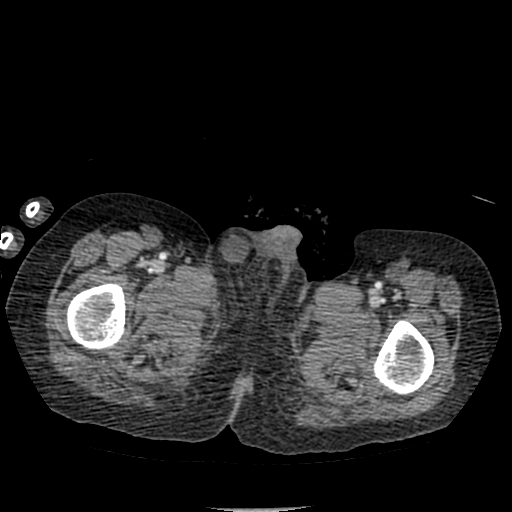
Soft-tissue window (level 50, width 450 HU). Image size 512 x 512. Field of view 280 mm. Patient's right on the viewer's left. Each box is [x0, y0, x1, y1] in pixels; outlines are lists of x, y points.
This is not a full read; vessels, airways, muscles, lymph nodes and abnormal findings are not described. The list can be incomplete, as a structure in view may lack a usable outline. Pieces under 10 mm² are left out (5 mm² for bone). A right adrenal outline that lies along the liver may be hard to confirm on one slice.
Axial CT image, male aged 12, IV and oral contrast given.
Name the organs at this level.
Gonad, upper right femur and upper left femur.
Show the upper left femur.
Outline 400,320 413,325 428,342 433,352 431,372 424,382 410,393 401,393 389,387 379,380 374,370 380,350 394,325.
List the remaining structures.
Gonad: [220, 231, 249, 263]
Upper right femur: outline 103,284 116,284 123,292 123,330 114,342 100,347 89,347 71,336 67,324 67,310 71,301 77,295
Body surface (skin): outline 114,192 165,202 189,215 211,233 234,227 291,226 300,238 302,262 316,277 341,271 351,258 357,238 369,230 422,230 452,236 467,244 482,259 497,295 499,330 483,372 460,409 441,428 402,441 367,445 339,453 273,453 252,447 229,433 202,441 148,439 69,419 47,403 26,368 10,326 7,299 22,252 45,225 86,198